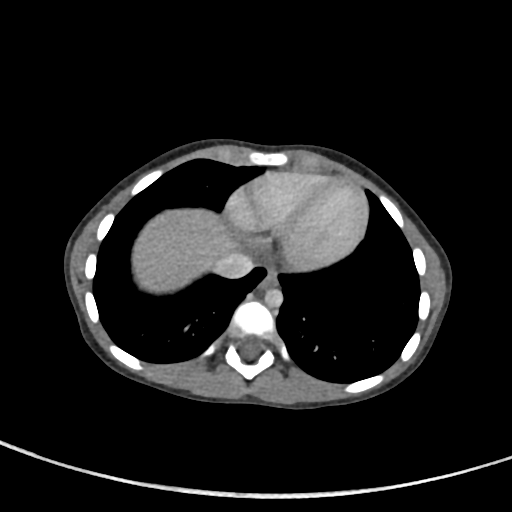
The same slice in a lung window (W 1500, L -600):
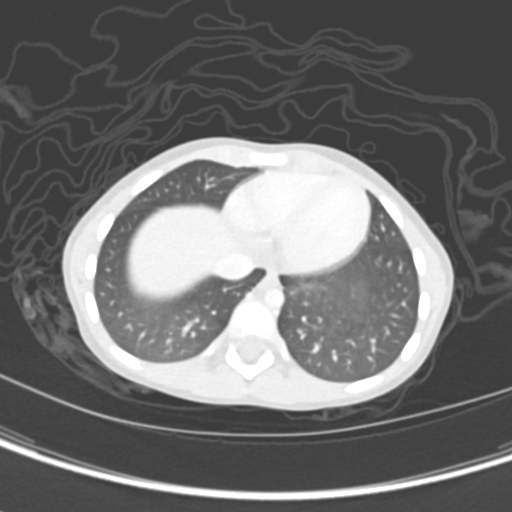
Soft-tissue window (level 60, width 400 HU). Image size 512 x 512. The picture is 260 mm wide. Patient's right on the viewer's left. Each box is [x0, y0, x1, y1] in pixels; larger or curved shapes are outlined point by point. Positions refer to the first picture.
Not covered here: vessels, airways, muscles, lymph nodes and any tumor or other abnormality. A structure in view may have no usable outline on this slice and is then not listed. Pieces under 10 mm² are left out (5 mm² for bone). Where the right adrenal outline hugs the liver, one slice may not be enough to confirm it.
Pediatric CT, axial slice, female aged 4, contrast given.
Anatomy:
[{"structure": "right lung", "location": ["outline 193,160 212,160 235,168 255,167 260,171 238,184 218,209 205,205 175,205 163,207 150,215 136,231 129,246 127,270 131,286 138,294 157,300 185,292 207,276 239,280 257,268 264,270 264,275 235,306 225,328 200,353 180,361 147,361 123,349 100,319 94,296 98,253 116,217 135,196 167,172"]},
{"structure": "liver", "location": ["outline 182,210 222,216 239,248 218,259 180,287 161,292 146,289 137,281 133,271 136,242 155,217 164,212"]},
{"structure": "heart", "location": ["outline 266,172 340,176 354,182 367,201 363,237 342,258 306,271 287,271 249,249 232,231 225,204 238,188"]},
{"structure": "spinal canal", "location": ["outline 250,338 256,340 260,344 261,351 257,357 248,360 240,354 239,346 242,342"]},
{"structure": "esophagus", "location": ["[260, 274, 277, 289]"]},
{"structure": "left lung", "location": ["outline 369,192 395,223 411,251 419,285 417,321 395,360 382,371 354,381 329,381 303,369 278,332 276,321 284,303 284,288 279,278 283,274 321,274 337,268 353,256 368,233"]},
{"structure": "skeleton", "location": ["[85, 254, 95, 278]", "[85, 292, 97, 321]", "[97, 214, 113, 239]", "[110, 346, 140, 369]", "[132, 171, 161, 193]", "[206, 346, 213, 354]", "outline 230,346 234,348 239,357 240,362 244,365 255,365 268,350 273,356 272,362 266,368 249,379 227,362 226,354", "outline 249,302 257,302 269,312 272,319 272,329 270,331 265,331 261,334 252,332 247,333 234,322 234,317 237,310 242,305", "[250, 153, 286, 164]", "[282, 346, 287, 357]", "[346, 376, 382, 392]", "[380, 196, 403, 226]", "[402, 333, 419, 360]", "[413, 248, 425, 274]", "[419, 292, 430, 319]"]},
{"structure": "outer skin contour", "location": ["outline 216,139 271,145 304,144 341,152 379,176 425,224 449,262 451,291 428,352 404,379 371,397 325,407 291,409 215,403 174,395 126,377 106,364 89,346 80,329 64,275 64,255 73,231 106,193 140,167 176,148"]}]